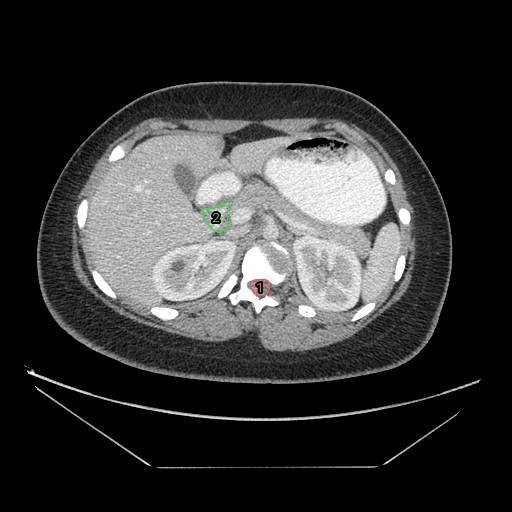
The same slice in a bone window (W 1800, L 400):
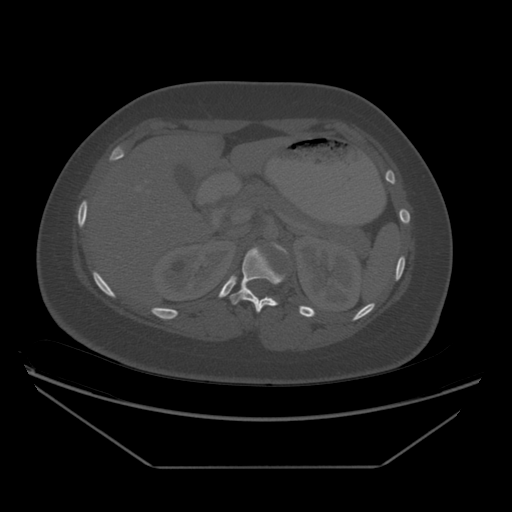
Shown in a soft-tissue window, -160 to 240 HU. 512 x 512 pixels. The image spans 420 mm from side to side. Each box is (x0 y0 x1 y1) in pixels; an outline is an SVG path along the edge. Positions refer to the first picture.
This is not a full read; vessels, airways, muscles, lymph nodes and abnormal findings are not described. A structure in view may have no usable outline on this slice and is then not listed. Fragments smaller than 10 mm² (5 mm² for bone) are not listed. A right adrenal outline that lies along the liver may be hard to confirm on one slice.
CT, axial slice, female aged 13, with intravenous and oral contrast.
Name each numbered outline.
1: vertebral canal
2: duodenum
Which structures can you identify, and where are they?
- Vertebral canal: (250 279 269 296)
- Liver: outline M159 135L220 137L223 148L219 157L228 161L232 149L240 144L274 137L291 138L271 150L259 170L250 175L218 167L198 179L185 162L174 164L172 176L175 183L212 233L202 241L173 245L157 257L150 279L161 302L142 305L119 295L96 267L87 247L86 223L92 198L106 173L136 146Z; area 102.4 cm²
- Gallbladder: (174 164 196 196); area 3.5 cm²
- Spleen: outline M390 222H393L397 226L400 238L395 263L389 279L380 294L374 299L365 302L362 298L363 272L379 231L384 225Z; area 12.6 cm²
- Stomach: (194 169 242 208); outline M324 135L354 144L377 167L385 190L386 206L368 223L348 228L320 222L289 202L264 177L266 160L280 146L291 140Z; area 64.9 cm²
- Pancreas: outline M253 179L268 186L312 222L333 229L362 230L366 232L370 240L369 253L363 258L341 241L324 237L318 234L314 227L285 213L273 211L266 207H258L254 211L246 207H238L230 213V209L238 194Z; area 15.5 cm²
- Duodenum: (200 202 229 232); area 4.0 cm²
- Right kidney: outline M225 240L236 245L235 252L221 280L208 292L191 299L171 300L163 297L156 290L152 281V269L159 257L166 251L182 245Z; area 25.1 cm²
- Left kidney: outline M303 236L323 238L346 246L354 252L360 265V286L353 306L342 311H327L318 307L307 296L299 280L293 249V243Z; area 27.0 cm²
- Bone: (77 200 87 226); outline M94 271L97 272L109 286L115 294L114 297L105 293L98 286L94 280Z; (109 146 124 160); (151 307 177 319); outline M232 275L236 277L235 284L226 295L223 297H219L218 294L222 286Z; outline M253 247H257L263 254L266 255L265 258L269 266L277 274L282 276V280L276 284L265 278L252 279L246 283V286L259 299L267 296L271 297L277 302V304L274 306L264 305L258 312L249 300L240 299L234 304L230 299V295L236 293L241 288V281L244 276L242 273V263L248 250Z; (273 243 285 251); (299 305 314 317); outline M372 302L374 306L371 311L356 320L352 319L361 308Z; (385 170 395 184); (394 256 405 280); (398 208 410 224)
- Body surface (skin): outline M216 81L303 82L346 90L378 108L415 148L433 177L445 206L451 232V270L433 333L423 348L408 361L374 375L306 385L194 381L124 365L84 345L55 321L40 290L36 251L48 199L71 156L105 120L137 98L169 86Z